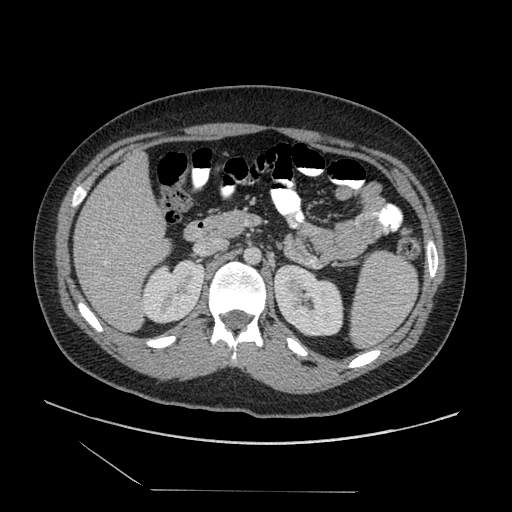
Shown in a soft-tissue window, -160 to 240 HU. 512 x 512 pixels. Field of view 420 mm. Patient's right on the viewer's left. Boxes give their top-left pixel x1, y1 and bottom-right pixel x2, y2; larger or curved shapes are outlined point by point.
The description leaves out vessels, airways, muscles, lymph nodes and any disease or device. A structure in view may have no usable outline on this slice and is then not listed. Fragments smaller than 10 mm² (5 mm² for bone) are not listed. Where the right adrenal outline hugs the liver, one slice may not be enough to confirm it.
Pediatric CT, axial slice, male aged 15, with intravenous and oral contrast.
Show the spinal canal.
At x1=226 y1=310 x2=247 y2=328.
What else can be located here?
- Liver: outline [139, 148, 147, 154, 150, 190, 166, 223, 164, 237, 172, 244, 167, 256, 150, 268, 141, 282, 141, 325, 135, 331, 126, 332, 108, 323, 84, 293, 76, 269, 74, 237, 81, 210, 95, 187]
- Right kidney: outline [185, 260, 201, 264, 204, 269, 197, 302, 188, 313, 174, 321, 157, 322, 151, 319, 144, 310, 142, 300, 146, 282, 162, 266, 166, 265, 173, 272, 177, 265]
- Large intestine: x1=155 y1=149 x2=193 y2=226; x1=397 y1=224 x2=422 y2=259
- Duodenum: outline [196, 219, 201, 219, 203, 221, 204, 227, 207, 230, 217, 231, 220, 235, 205, 236, 191, 241, 187, 240, 184, 237, 184, 230, 191, 221]
- Small intestine: outline [279, 139, 303, 142, 328, 160, 353, 156, 363, 161, 369, 176, 382, 184, 382, 197, 401, 209, 403, 222, 400, 227, 370, 244, 353, 259, 311, 270, 288, 259, 282, 252, 287, 222, 266, 190, 271, 180, 268, 175, 254, 187, 237, 186, 222, 199, 215, 172, 205, 190, 192, 192, 189, 154, 192, 146, 214, 146, 218, 164, 236, 152, 253, 155]
- Pancreas: x1=205 y1=210 x2=247 y2=236
- Left kidney: outline [288, 264, 302, 268, 317, 280, 330, 281, 337, 288, 342, 306, 342, 322, 336, 331, 327, 335, 307, 334, 294, 327, 282, 315, 274, 283, 278, 269]
- Spleen: outline [376, 250, 395, 253, 411, 263, 418, 276, 418, 292, 405, 318, 387, 337, 373, 346, 359, 348, 350, 338, 352, 303, 363, 264]
- Skeleton: outline [79, 187, 85, 192, 85, 195, 75, 207, 72, 207, 69, 205, 69, 198, 74, 194, 77, 188]; outline [80, 303, 82, 303, 94, 315, 101, 326, 100, 331, 97, 330, 81, 314, 78, 306]; x1=147 y1=336 x2=174 y2=348; outline [231, 262, 238, 262, 254, 269, 263, 282, 265, 299, 263, 309, 257, 317, 261, 345, 257, 345, 254, 341, 239, 341, 234, 348, 233, 345, 230, 346, 222, 339, 218, 339, 214, 343, 211, 341, 216, 323, 209, 305, 210, 287, 216, 273] with a hole [234, 308, 255, 315, 247, 329, 235, 340, 218, 317, 219, 313]; x1=232 y1=353 x2=235 y2=358; outline [288, 338, 291, 338, 296, 341, 305, 350, 306, 354, 300, 355, 293, 351, 288, 346]; outline [373, 350, 379, 351, 379, 354, 373, 360, 357, 367, 349, 366, 355, 358]; x1=426 y1=240 x2=437 y2=276
- Outer skin contour: outline [243, 84, 313, 90, 384, 114, 409, 131, 429, 153, 459, 213, 467, 255, 465, 285, 459, 310, 445, 342, 431, 362, 405, 386, 346, 413, 296, 420, 261, 419, 245, 413, 217, 413, 159, 405, 119, 391, 87, 375, 65, 356, 48, 328, 38, 300, 32, 266, 36, 219, 50, 182, 74, 149, 105, 123, 151, 100, 190, 90]